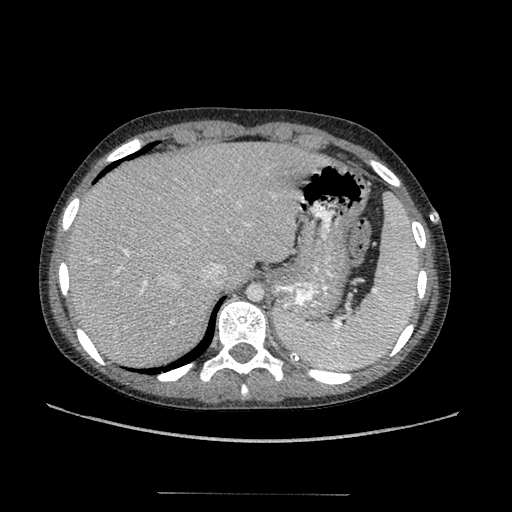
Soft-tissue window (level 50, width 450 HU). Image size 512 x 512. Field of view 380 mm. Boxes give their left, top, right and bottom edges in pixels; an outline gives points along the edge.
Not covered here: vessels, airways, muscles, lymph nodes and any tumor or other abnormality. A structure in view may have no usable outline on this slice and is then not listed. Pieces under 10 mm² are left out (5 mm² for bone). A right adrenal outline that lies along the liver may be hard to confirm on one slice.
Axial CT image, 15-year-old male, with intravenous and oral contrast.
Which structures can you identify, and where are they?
- Liver: outline (264, 141) (299, 146) (335, 159) (306, 171) (297, 180) (293, 191) (294, 242) (288, 256) (279, 261) (256, 261) (252, 266) (253, 273) (244, 285) (220, 291) (208, 310) (199, 340) (173, 360) (150, 367) (129, 367) (105, 357) (77, 323) (69, 301) (67, 237) (83, 197) (111, 170) (137, 158) (210, 142); area 211.6 cm²
- Right lung: outline (212, 317) (213, 334) (211, 336) (209, 344) (194, 359) (181, 365) (173, 365) (175, 362) (189, 354) (204, 339); area 2.4 cm²
- Vertebral canal: left=229, top=343, right=256, bottom=363
- Stomach: outline (330, 164) (358, 170) (367, 182) (368, 196) (363, 210) (351, 223) (346, 235) (350, 266) (341, 302) (331, 315) (310, 320) (276, 303) (261, 278) (286, 266) (296, 253) (299, 227) (295, 189) (299, 181) (308, 172); area 52.7 cm²
- Spleen: outline (385, 191) (391, 192) (404, 208) (415, 241) (416, 285) (407, 321) (390, 349) (365, 367) (338, 371) (310, 365) (282, 343) (274, 326) (272, 309) (281, 308) (308, 322) (341, 324) (359, 307) (374, 284) (384, 222) (382, 194); area 55.4 cm²
- Large bowel: left=348, top=216, right=371, bottom=266; area 4.8 cm²
- Bone: left=59, top=263, right=69, bottom=294; outline (76, 198) (79, 201) (77, 211) (69, 227) (67, 229) (64, 229) (62, 225) (64, 212) (68, 205); outline (78, 329) (83, 331) (90, 340) (103, 361) (102, 364) (94, 359) (84, 349) (77, 336); outline (135, 139) (138, 140) (140, 143) (137, 149) (117, 159) (110, 161) (107, 159) (115, 150); outline (188, 364) (191, 364) (191, 367) (183, 375) (173, 381) (161, 381) (158, 378) (158, 376) (163, 373); outline (237, 301) (246, 306) (256, 307) (263, 314) (266, 323) (262, 346) (280, 362) (281, 379) (277, 380) (265, 367) (255, 367) (247, 373) (240, 373) (225, 367) (215, 371) (207, 381) (201, 379) (200, 375) (205, 363) (214, 358) (224, 347) (219, 337) (220, 314) (228, 304) with a hole (240, 341) (250, 343) (257, 350) (257, 353) (246, 363) (238, 363) (228, 353) (228, 350); left=241, top=385, right=247, bottom=394; left=309, top=369, right=350, bottom=384; outline (372, 161) (377, 162) (388, 169) (397, 178) (399, 184) (393, 185) (387, 182) (374, 169) (371, 164); outline (409, 325) (411, 325) (413, 329) (407, 341) (398, 351) (393, 355) (390, 355) (401, 333); left=412, top=222, right=425, bottom=247; left=417, top=270, right=426, bottom=298
- Body surface (skin): outline (181, 108) (277, 108) (342, 118) (374, 133) (406, 165) (439, 217) (449, 257) (450, 286) (447, 310) (439, 333) (423, 360) (405, 378) (380, 393) (328, 407) (192, 411) (152, 405) (122, 395) (89, 377) (58, 348) (42, 312) (38, 277) (44, 233) (60, 195) (87, 156) (114, 130) (147, 114)